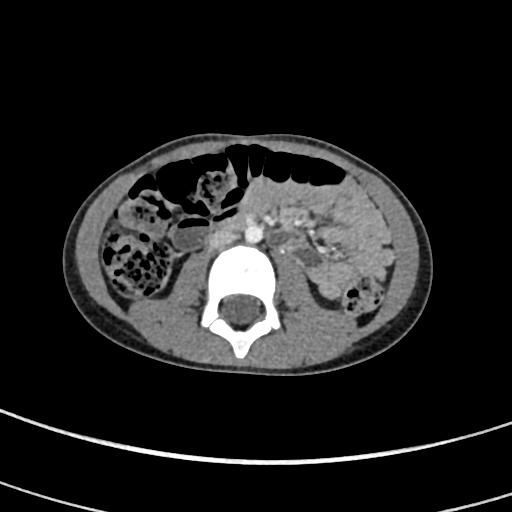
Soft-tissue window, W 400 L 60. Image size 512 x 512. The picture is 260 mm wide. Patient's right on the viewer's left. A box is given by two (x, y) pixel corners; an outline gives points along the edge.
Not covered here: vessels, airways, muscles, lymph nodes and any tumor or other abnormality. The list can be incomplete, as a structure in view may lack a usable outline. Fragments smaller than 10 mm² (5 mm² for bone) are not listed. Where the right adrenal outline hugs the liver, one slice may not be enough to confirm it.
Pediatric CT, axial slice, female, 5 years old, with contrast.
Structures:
Duodenum: (239, 223)-(246, 231)
Small intestine: outline (348, 176) (354, 178) (367, 193) (389, 228) (393, 263) (386, 267) (384, 282) (354, 275) (343, 287) (340, 297) (329, 297) (320, 291) (287, 250) (283, 247) (272, 249) (267, 242) (269, 230) (295, 228) (305, 233) (306, 241) (328, 262) (350, 262) (354, 259) (349, 248) (324, 239) (318, 231) (321, 227) (336, 227) (339, 222) (335, 218) (299, 206) (283, 206) (257, 219) (249, 215) (233, 228) (213, 231) (206, 243) (198, 248) (181, 251) (172, 243) (172, 231) (180, 220) (187, 217) (210, 218) (237, 206) (256, 178) (263, 177) (279, 185) (292, 183) (328, 188) (340, 184); 28.9 cm²
Large intestine: outline (236, 143) (260, 144) (275, 150) (324, 158) (345, 170) (346, 175) (340, 182) (329, 186) (292, 181) (276, 183) (263, 175) (255, 177) (235, 205) (206, 217) (187, 215) (174, 224) (169, 240) (176, 256) (167, 280) (158, 292) (141, 299) (119, 294) (100, 263) (99, 244) (110, 214) (129, 188) (142, 175) (166, 163); outline (356, 276) (367, 278) (378, 284) (383, 290) (383, 299) (379, 306) (375, 309) (361, 315) (354, 316) (346, 313) (343, 309) (342, 304) (345, 287) (349, 281); 42.2 cm²
Bones: outline (232, 247) (254, 249) (262, 252) (268, 259) (275, 281) (272, 304) (279, 322) (277, 328) (272, 327) (267, 333) (256, 338) (242, 358) (236, 356) (228, 340) (202, 324) (209, 300) (210, 271) (219, 255) with a hole (231, 293) (251, 294) (261, 299) (266, 306) (265, 319) (245, 332) (235, 332) (223, 320) (217, 319) (217, 303)
Skin surface: outline (197, 134) (220, 134) (246, 141) (280, 134) (313, 138) (360, 158) (390, 179) (417, 212) (431, 248) (429, 294) (423, 310) (407, 333) (381, 353) (341, 369) (277, 376) (206, 371) (165, 363) (131, 351) (96, 330) (74, 304) (64, 278) (64, 242) (76, 212) (99, 184) (121, 168) (163, 144)